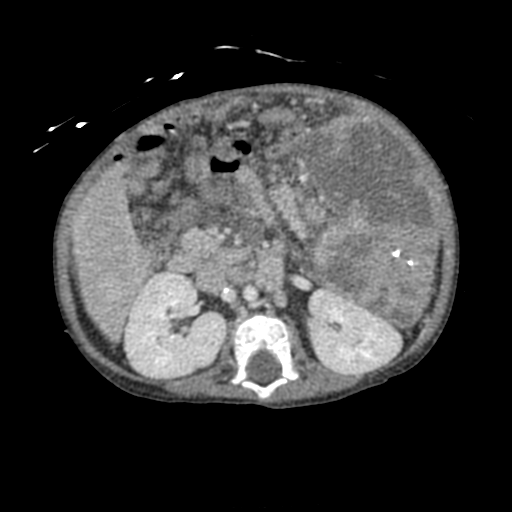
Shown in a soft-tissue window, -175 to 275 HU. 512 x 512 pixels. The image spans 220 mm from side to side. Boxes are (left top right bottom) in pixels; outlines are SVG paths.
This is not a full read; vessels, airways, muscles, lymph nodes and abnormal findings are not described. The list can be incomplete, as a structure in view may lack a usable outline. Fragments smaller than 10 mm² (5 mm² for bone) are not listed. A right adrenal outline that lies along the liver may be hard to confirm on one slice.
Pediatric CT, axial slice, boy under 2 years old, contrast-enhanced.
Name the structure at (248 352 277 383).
Spinal canal.
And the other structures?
Liver: outline M122 161L127 164L125 189L129 214L153 271L134 295L120 339L114 343L94 324L84 305L76 272L72 227L76 212L94 181Z; 16.6 cm²
Large intestine: outline M238 96L244 98L245 105L237 112L216 121H199L163 143L158 151L148 153L130 162L125 159L112 161L111 156L118 148L137 134L163 120L191 108L220 104Z; outline M281 105L289 106L295 111L307 135L303 145L287 158L275 163H267L263 159V155L268 148L279 139L282 133V128L279 124L261 123L258 120V113L264 106Z; 8.0 cm²
Right kidney: outline M160 272L190 278L197 292L191 306L167 314V332L171 338H185L194 320L209 311L219 314L225 322V337L215 360L207 367H199L172 379L141 375L130 365L124 348V333L132 305L147 282Z; 13.4 cm²
Small intestine: outline M222 121L227 130L244 129L258 141L261 155L254 171L283 221L286 237L284 240L277 237L270 241L264 239L253 247L245 243L246 236L242 231L220 221L205 228L191 224L177 236L180 253H172L157 270L130 212L127 192L129 166L159 152L164 145L197 124Z; 26.2 cm²
Duodenum: (166 255 199 272); (213 246 251 263); 1.9 cm²
Pancreas: (178 226 220 260); outline M277 183L287 184L291 188L299 212L309 230V233L306 238L300 239L295 235L271 199L269 189Z; 3.8 cm²
Spleen: outline M347 114L366 116L390 132L418 168L433 200L439 240L435 276L423 311L410 327L394 325L366 307L315 284L304 270L303 243L311 230L294 193L298 158L314 128Z; 42.1 cm²
Left kidney: outline M319 288L328 290L394 327L402 339L399 352L385 364L354 375L338 373L323 365L314 351L307 328L308 300Z; 10.5 cm²
Bones: outline M257 315L275 318L285 326L289 343L291 368L297 374L295 379H288L285 383L275 387L265 397H261L255 390L242 384V382L246 381L265 388L282 376V364L277 356L266 347L264 340L247 358L244 367L245 377L237 383L232 381L239 369L234 340L236 331L239 325Z
Skin surface: outline M278 82L338 88L379 104L414 133L437 163L451 194L459 236L457 284L441 333L428 352L404 372L368 389L326 403L290 408L178 403L157 401L121 389L99 373L78 350L64 326L58 307L53 279V236L68 191L106 146L159 110L211 92Z